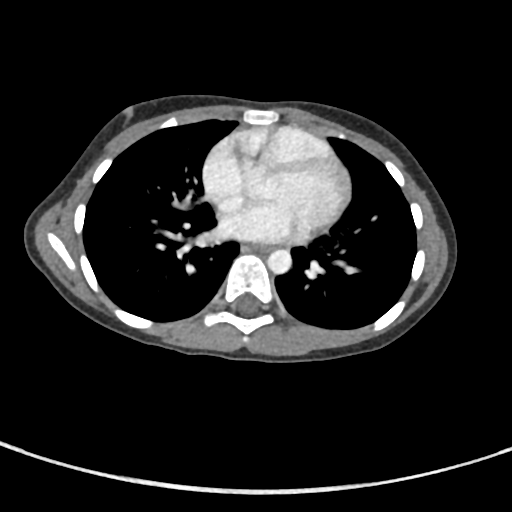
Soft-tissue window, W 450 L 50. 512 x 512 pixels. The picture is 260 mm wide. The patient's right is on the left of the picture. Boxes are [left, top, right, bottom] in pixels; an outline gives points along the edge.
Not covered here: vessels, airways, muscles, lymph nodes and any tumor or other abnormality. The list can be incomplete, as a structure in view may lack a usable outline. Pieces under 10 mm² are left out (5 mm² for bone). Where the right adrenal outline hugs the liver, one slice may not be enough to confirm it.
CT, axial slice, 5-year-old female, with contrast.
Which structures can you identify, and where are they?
- Spinal canal: [237, 295, 259, 317]
- Right lung: outline 209,120 234,122 235,125 207,150 199,178 193,172 189,175 187,165 183,167 184,193 171,189 169,206 180,212 194,212 197,206 207,204 215,224 188,235 186,231 192,228 188,221 182,221 176,231 163,227 155,217 149,217 147,221 155,236 177,245 169,250 183,265 188,278 198,274 189,256 193,248 212,249 234,242 237,252 230,259 215,292 196,312 163,321 131,313 104,290 92,268 84,244 86,207 112,163 135,143 165,128 with a hole 155,241 163,241 170,247 166,252 160,252 151,246
- Left lung: outline 334,138 354,144 383,165 399,187 415,228 415,254 403,290 384,313 357,327 326,327 303,321 287,309 276,288 276,279 297,267 293,249 307,250 312,245 328,258 338,256 327,263 346,276 367,273 363,267 341,257 348,250 342,246 342,239 346,235 356,236 363,228 360,225 346,226 344,230 333,233 352,203 354,190 352,174 331,143 with a hole 312,257 320,261 328,274 324,278 319,277 304,294 303,285 307,279 303,269; [319, 238, 332, 247]
- Heart: outline 265,126 288,126 314,135 327,145 347,172 350,195 344,209 331,225 309,240 266,243 238,238 224,228 206,195 203,171 211,150 235,132
- Esophagus: [249, 245, 271, 253]
- Right nipple region: [122, 107, 133, 127]
- Bones: [48, 233, 74, 269]; [74, 204, 85, 232]; [80, 255, 97, 290]; [93, 159, 111, 182]; [115, 310, 151, 328]; [161, 118, 177, 127]; outline 221,312 227,312 244,319 253,319 265,315 270,315 273,320 270,323 266,323 257,327 249,333 244,333 233,324 226,321 219,321 211,325 207,325 205,323 204,320 206,316 216,315; [226, 255, 271, 302]; [244, 110, 277, 124]; [374, 302, 404, 330]; [386, 162, 404, 185]; [411, 203, 422, 228]; [412, 250, 424, 279]
- Skin surface: outline 177,95 315,102 363,116 391,133 421,166 453,225 455,265 437,302 411,328 382,347 345,357 286,363 195,355 143,343 95,322 74,308 32,262 24,239 26,223 35,208 114,116 135,104